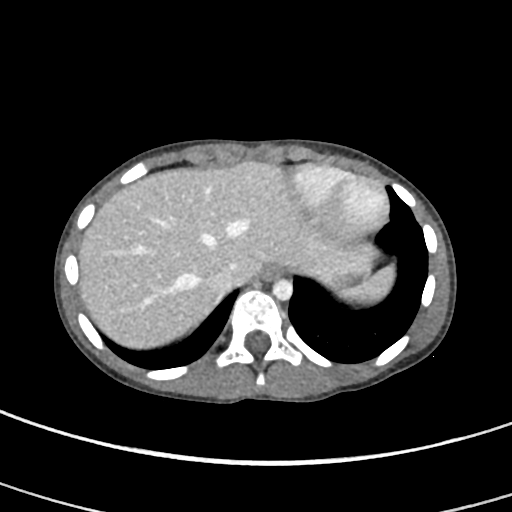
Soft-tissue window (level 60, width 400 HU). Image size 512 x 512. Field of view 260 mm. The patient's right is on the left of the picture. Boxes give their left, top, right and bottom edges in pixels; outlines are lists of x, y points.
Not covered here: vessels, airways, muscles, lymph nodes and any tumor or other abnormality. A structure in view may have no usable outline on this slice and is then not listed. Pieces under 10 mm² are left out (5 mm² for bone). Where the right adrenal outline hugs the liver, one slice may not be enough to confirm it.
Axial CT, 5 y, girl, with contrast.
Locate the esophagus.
Outline (271, 262) (279, 263) (285, 266) (287, 269) (287, 274) (277, 280) (268, 282) (259, 276) (259, 271) (265, 264).
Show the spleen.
Outline (389, 265) (393, 265) (394, 267) (393, 279) (387, 292) (376, 301) (353, 301) (345, 299) (337, 293) (339, 290) (354, 288) (362, 284) (377, 272).
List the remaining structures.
Vertebral canal: left=249, top=335, right=268, bottom=353
Right lung: outline (230, 295) (233, 295) (234, 299) (221, 330) (211, 344) (197, 358) (188, 363) (158, 369) (143, 367) (121, 357) (112, 347) (112, 345) (115, 345) (128, 352) (135, 352) (137, 354) (149, 354) (169, 350) (187, 340)
Left lung: outline (390, 191) (409, 209) (421, 229) (427, 251) (427, 272) (417, 310) (402, 335) (376, 355) (362, 361) (329, 359) (311, 347) (290, 320) (294, 283) (300, 280) (311, 285) (334, 310) (345, 314) (364, 312) (384, 303) (398, 283) (403, 255) (378, 240) (391, 221)
Heart: outline (299, 164) (318, 164) (376, 180) (383, 187) (389, 203) (385, 224) (355, 243) (333, 243) (321, 238) (297, 213) (286, 190) (284, 173)
Liver: outline (247, 161) (281, 169) (283, 187) (291, 208) (321, 241) (341, 246) (373, 245) (378, 251) (369, 268) (362, 272) (342, 272) (330, 282) (299, 273) (278, 260) (266, 261) (244, 281) (228, 271) (213, 272) (206, 280) (207, 286) (215, 292) (212, 304) (180, 337) (145, 347) (126, 345) (110, 337) (89, 312) (80, 284) (81, 243) (101, 208) (128, 186) (160, 173) (184, 169) (225, 169)
Stomach: left=333, top=274, right=358, bottom=288
Bone: left=65, top=255, right=78, bottom=284; left=77, top=204, right=94, bottom=228; left=78, top=314, right=102, bottom=348; left=121, top=163, right=146, bottom=183; left=148, top=367, right=186, bottom=380; outline (250, 291) (258, 291) (273, 300) (281, 319) (281, 336) (295, 351) (301, 354) (300, 362) (297, 365) (283, 358) (265, 359) (264, 357) (271, 347) (271, 339) (268, 333) (258, 328) (249, 331) (243, 340) (243, 346) (252, 356) (252, 361) (246, 363) (236, 361) (222, 366) (218, 365) (218, 358) (228, 349) (232, 340) (232, 316) (236, 302) (242, 295); outline (290, 326) (307, 346) (326, 359) (330, 363) (330, 365) (321, 366) (313, 362) (292, 342) (288, 340) (286, 335) (288, 328); outline (405, 336) (408, 338) (408, 340) (402, 350) (386, 363) (378, 365) (376, 362) (379, 356) (385, 350); left=393, top=184, right=415, bottom=206; left=422, top=275, right=435, bottom=305; left=423, top=225, right=437, bottom=252
Body surface (skin): outline (198, 139) (297, 139) (339, 144) (379, 160) (413, 185) (441, 219) (455, 263) (453, 313) (438, 345) (417, 363) (373, 385) (327, 399) (294, 403) (204, 404) (163, 399) (133, 389) (96, 366) (68, 334) (56, 304) (54, 263) (64, 227) (84, 195) (125, 161) (158, 146)